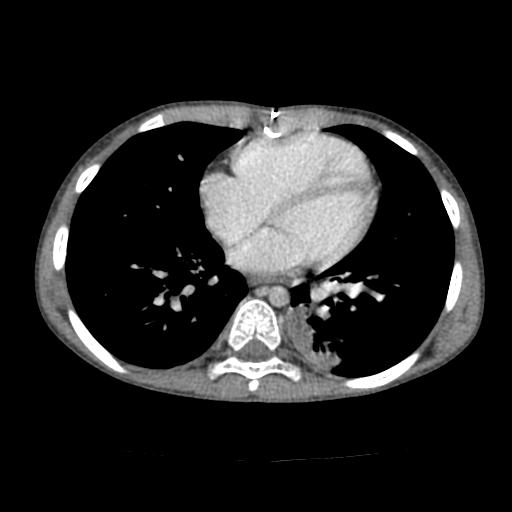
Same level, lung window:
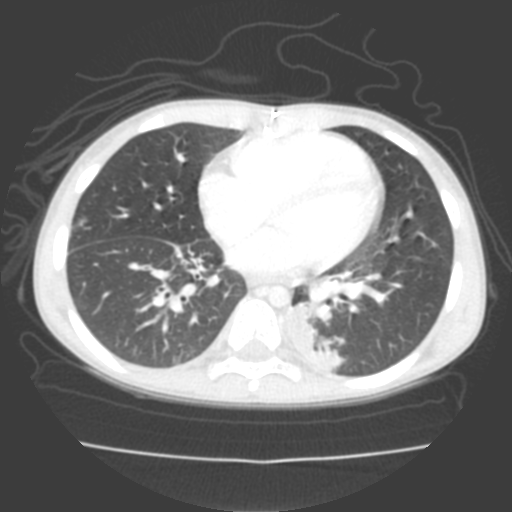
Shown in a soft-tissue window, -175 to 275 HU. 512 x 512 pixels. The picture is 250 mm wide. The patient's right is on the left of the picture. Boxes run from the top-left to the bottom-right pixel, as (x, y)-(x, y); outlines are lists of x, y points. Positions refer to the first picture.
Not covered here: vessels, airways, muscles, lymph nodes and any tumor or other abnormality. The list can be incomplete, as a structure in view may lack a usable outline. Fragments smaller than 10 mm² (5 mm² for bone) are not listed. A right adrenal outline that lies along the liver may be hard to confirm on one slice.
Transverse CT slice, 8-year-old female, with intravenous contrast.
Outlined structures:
The spinal canal is at (242, 340)-(266, 355). Right lung: outline (179, 122) (232, 128) (242, 133) (203, 168) (197, 196) (203, 225) (221, 249) (223, 264) (242, 276) (247, 291) (216, 337) (198, 355) (170, 367) (147, 367) (115, 355) (82, 320) (66, 277) (68, 240) (78, 200) (106, 161) (132, 137) with a hole (191, 257) (200, 257) (206, 270) (195, 276) (191, 274) (188, 271) (194, 266) with a hole (148, 265) (170, 273) (165, 282) (173, 293) (186, 283) (195, 285) (196, 291) (184, 302) (181, 312) (176, 313) (166, 305) (139, 311) (151, 301) (157, 289) (162, 289) (162, 282) (146, 268) with a hole (214, 273) (220, 280) (214, 286) (207, 286) (204, 279). Left lung at (292, 285)-(309, 304); outline (343, 125) (367, 128) (414, 156) (431, 177) (453, 232) (453, 262) (447, 292) (431, 328) (421, 342) (396, 363) (376, 373) (357, 376) (339, 375) (335, 371) (344, 359) (331, 347) (331, 339) (318, 337) (318, 331) (311, 322) (318, 318) (327, 323) (332, 316) (331, 310) (344, 301) (343, 296) (355, 300) (366, 294) (380, 304) (389, 293) (368, 284) (380, 277) (378, 273) (370, 273) (362, 279) (352, 278) (347, 269) (326, 274) (365, 238) (377, 221) (384, 199) (384, 185) (370, 157) (351, 139) (333, 130). The heart is at outline (294, 130) (341, 138) (365, 154) (375, 174) (378, 191) (373, 219) (363, 237) (346, 255) (313, 275) (257, 274) (236, 269) (227, 261) (202, 216) (199, 186) (204, 170) (216, 156) (240, 141). Esophagus at (245, 274)-(263, 289). Skeleton: (53, 228)-(67, 268); outline (70, 313) (73, 313) (79, 319) (91, 336) (110, 355) (122, 369) (122, 371) (115, 370) (108, 366) (85, 345) (76, 333) (70, 321); (76, 165)-(98, 191); (140, 115)-(163, 130); outline (230, 358) (234, 358) (242, 363) (267, 362) (274, 358) (280, 358) (281, 361) (289, 362) (298, 368) (299, 378) (295, 380) (280, 371) (271, 371) (257, 378) (256, 379) (258, 385) (254, 390) (251, 390) (249, 388) (249, 384) (252, 379) (236, 371) (225, 371) (214, 377) (211, 377) (211, 369) (216, 364) (224, 362); (229, 299)-(279, 349); outline (413, 355) (415, 355) (413, 363) (403, 373) (387, 383) (368, 388) (353, 388) (348, 385) (348, 383) (353, 380) (372, 376) (383, 372); (386, 132)-(416, 153); (442, 191)-(459, 226); (447, 264)-(462, 309). Outer skin contour: outline (198, 100) (229, 100) (266, 106) (320, 104) (364, 111) (399, 125) (430, 148) (459, 184) (479, 239) (484, 305) (481, 321) (470, 342) (443, 365) (392, 389) (307, 404) (237, 404) (165, 394) (116, 379) (67, 347) (42, 316) (34, 282) (40, 233) (58, 189) (79, 158) (113, 129) (150, 109).